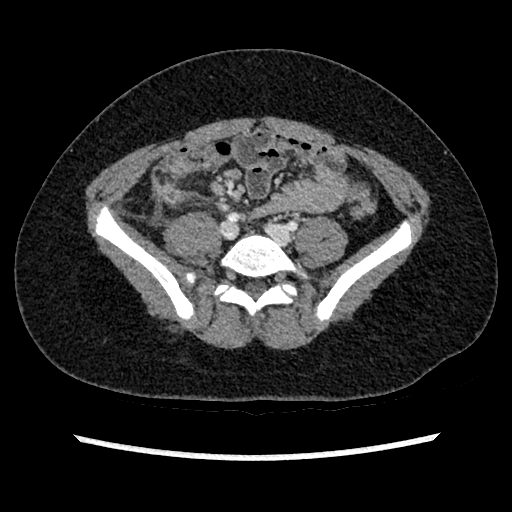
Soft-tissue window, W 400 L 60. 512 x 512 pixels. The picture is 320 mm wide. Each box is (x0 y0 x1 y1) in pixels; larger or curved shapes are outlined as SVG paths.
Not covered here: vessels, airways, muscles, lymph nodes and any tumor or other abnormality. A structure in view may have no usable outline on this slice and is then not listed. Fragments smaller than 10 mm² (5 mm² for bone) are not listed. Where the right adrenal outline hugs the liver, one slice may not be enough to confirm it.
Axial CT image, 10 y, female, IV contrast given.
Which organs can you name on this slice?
Large intestine and small intestine.
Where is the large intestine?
At (157 140 232 177); (349 198 377 219).
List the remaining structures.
Small intestine: outline M258 127L334 147L346 159V179L367 182L369 194L332 212L284 211L249 221L248 212L265 202L285 181L310 179L314 173L308 163L288 149L289 165L273 175L268 194L262 199L251 198L244 182L245 170L233 157L232 140Z
Skeleton: outline M104 207L107 208L114 221L124 233L163 265L174 277L181 292L192 305L193 313L187 319L178 315L171 298L160 282L146 267L96 232L97 217Z; (187 273 193 281); outline M223 284H225L229 289L231 287H234L237 290H241L255 302L264 292L278 285L280 287L283 284L290 285L295 289V294H290L285 291L284 293L291 299L290 302L267 303L259 309H257L253 314H251L246 307L241 304L227 302L220 299L222 294H216L214 292L218 286Z; (222 235 295 276); outline M404 222L409 225L411 232L410 243L360 276L343 293L329 317L321 320L317 315V307L327 296L340 276L385 243Z
Outer skin contour: outline M244 48L306 52L336 61L376 81L402 100L435 133L458 161L477 193L489 224L497 262L493 309L483 330L470 345L404 389L370 399L333 403L270 400L221 403L134 397L88 385L64 373L39 349L24 324L14 284L16 244L26 214L58 158L107 106L149 76L189 58Z